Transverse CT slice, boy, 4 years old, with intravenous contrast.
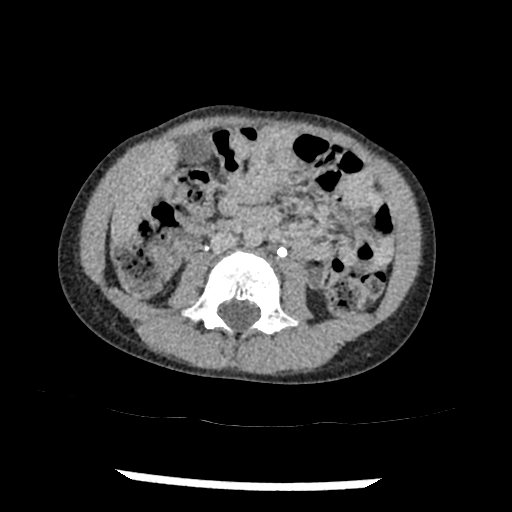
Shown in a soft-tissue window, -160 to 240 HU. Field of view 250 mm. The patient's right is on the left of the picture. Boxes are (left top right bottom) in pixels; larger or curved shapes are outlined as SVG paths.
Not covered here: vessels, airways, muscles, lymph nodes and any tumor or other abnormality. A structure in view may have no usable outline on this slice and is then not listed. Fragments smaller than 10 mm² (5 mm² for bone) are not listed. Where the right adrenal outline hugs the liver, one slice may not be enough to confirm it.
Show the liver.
Outline M171 141L174 144L177 159L174 166L148 201L127 243H118L111 234L112 220L124 189L142 164L160 146Z.
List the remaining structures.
- Gallbladder: (175 131 210 164)
- Small intestine: outline M264 126L302 129L339 142L354 151L372 171L387 197L395 226L393 255L384 268L366 273L347 269L326 287L317 289L304 281L286 248L267 241L259 226H246L240 234L218 231L205 237L202 247L193 252L181 244L190 214L220 199L226 188L241 175L243 164L256 148L259 131Z
- Large intestine: outline M246 125L256 128L257 139L241 164L240 174L226 186L221 196L193 209L185 219L184 232L178 242L186 258L155 295L140 299L127 293L114 269L110 241L114 240L120 246L130 242L149 203L177 164L198 166L210 159L212 131Z; (324 270 387 317)
- Skeleton: outline M237 251L251 253L269 266L278 286L279 307L297 322L295 325H287L268 334L253 327L261 316V310L255 302L247 298L231 297L217 306L216 313L229 329L222 326L207 328L201 318L193 319L184 314L204 293L212 270L224 258Z
- Outer skin contour: outline M214 105L292 110L336 120L392 152L419 181L434 225L435 264L431 289L411 334L381 363L341 379L305 384L194 375L151 363L118 349L95 334L72 309L59 278L58 248L68 212L88 176L109 152L128 138L185 112Z